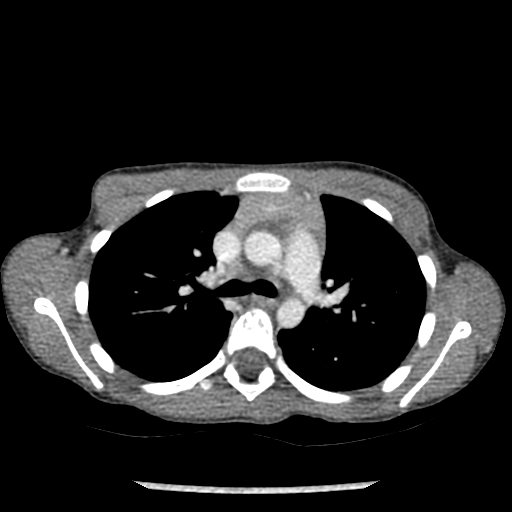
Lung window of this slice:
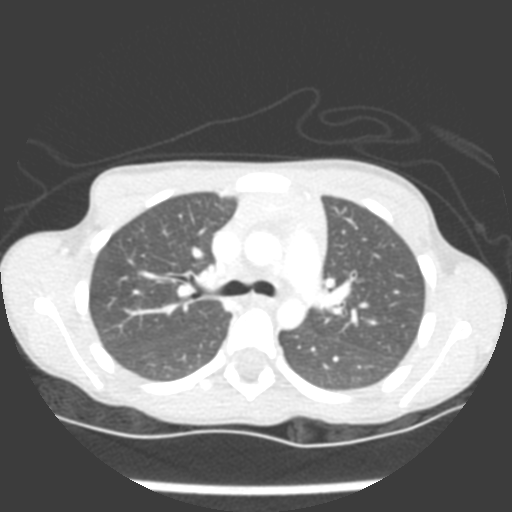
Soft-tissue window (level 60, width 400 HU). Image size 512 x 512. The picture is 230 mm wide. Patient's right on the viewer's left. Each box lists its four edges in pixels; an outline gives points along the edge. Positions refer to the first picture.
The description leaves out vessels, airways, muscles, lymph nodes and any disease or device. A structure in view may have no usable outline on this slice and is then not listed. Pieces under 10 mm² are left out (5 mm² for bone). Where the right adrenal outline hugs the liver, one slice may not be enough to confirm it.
Transverse CT slice, girl, 6 years old, IV and oral contrast given.
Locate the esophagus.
At left=239, top=294, right=271, bottom=306.
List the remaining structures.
- Spinal canal: left=236, top=347, right=263, bottom=378
- Right lung: outline (193, 192) (214, 192) (221, 198) (233, 198) (237, 203) (230, 219) (211, 238) (214, 261) (193, 275) (195, 283) (206, 292) (200, 299) (217, 300) (231, 315) (227, 334) (216, 353) (190, 373) (167, 381) (148, 379) (122, 366) (100, 340) (88, 303) (92, 270) (98, 253) (125, 224) (169, 198) with a hole (141, 271) (165, 277) (158, 282) (144, 277) with a hole (184, 282) (191, 283) (196, 290) (190, 295) (193, 301) (186, 311) (181, 307) (182, 299) (176, 291) with a hole (168, 303) (179, 305) (170, 314) (131, 316) (126, 311) (161, 307)
- Left lung: outline (324, 196) (349, 200) (390, 226) (415, 257) (425, 285) (423, 313) (407, 352) (383, 378) (363, 387) (326, 389) (311, 383) (288, 364) (278, 341) (279, 333) (296, 328) (311, 308) (340, 314) (350, 293) (352, 276) (340, 285) (332, 277) (323, 277) (328, 246) (328, 225) (322, 203)
- Skeleton: outline (39, 297) (47, 298) (53, 304) (78, 355) (102, 384) (100, 388) (95, 386) (89, 376) (75, 359) (65, 337) (56, 322) (47, 314) (40, 313) (35, 309) (34, 302); left=74, top=282, right=88, bottom=313; left=90, top=230, right=110, bottom=251; left=91, top=344, right=112, bottom=372; outline (220, 351) (223, 353) (225, 358) (224, 362) (222, 365) (202, 379) (203, 381) (207, 381) (209, 385) (206, 389) (204, 389) (201, 386) (199, 381) (196, 382) (189, 389) (180, 390) (172, 394) (156, 394) (149, 391) (145, 387) (146, 385) (151, 383) (172, 382) (185, 378) (210, 363) (218, 355); left=146, top=190, right=171, bottom=206; outline (230, 364) (236, 371) (238, 375) (238, 381) (241, 384) (257, 384) (259, 382) (259, 375) (267, 367) (270, 368) (272, 371) (273, 381) (269, 386) (256, 395) (253, 399) (249, 400) (239, 390) (235, 388) (224, 375) (226, 368); left=227, top=309, right=275, bottom=357; left=237, top=172, right=289, bottom=192; outline (278, 358) (282, 360) (287, 368) (307, 383) (325, 391) (340, 394) (345, 396) (346, 398) (337, 403) (333, 403) (318, 401) (308, 397) (302, 393) (280, 370) (277, 363); left=364, top=200, right=391, bottom=220; left=384, top=367, right=409, bottom=392; outline (459, 321) (465, 321) (470, 325) (470, 333) (464, 338) (457, 339) (449, 347) (433, 374) (412, 396) (410, 400) (404, 406) (401, 406) (400, 402) (402, 398) (429, 371) (435, 363) (442, 349) (445, 346) (452, 330); left=418, top=256, right=435, bottom=286; left=419, top=314, right=435, bottom=345
- Outer skin contour: outline (314, 160) (367, 164) (407, 182) (424, 200) (446, 241) (482, 266) (497, 283) (505, 307) (493, 349) (476, 376) (453, 395) (429, 407) (376, 423) (337, 423) (307, 417) (263, 425) (177, 423) (94, 397) (41, 367) (20, 343) (1, 303) (1, 257) (28, 237) (76, 224) (88, 208) (94, 186) (106, 173) (127, 166) (166, 162) (279, 163)